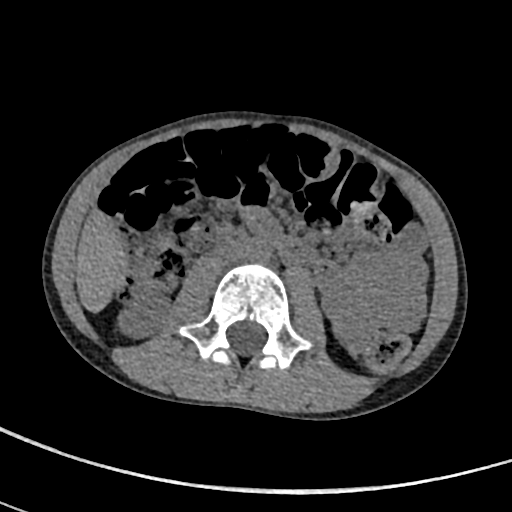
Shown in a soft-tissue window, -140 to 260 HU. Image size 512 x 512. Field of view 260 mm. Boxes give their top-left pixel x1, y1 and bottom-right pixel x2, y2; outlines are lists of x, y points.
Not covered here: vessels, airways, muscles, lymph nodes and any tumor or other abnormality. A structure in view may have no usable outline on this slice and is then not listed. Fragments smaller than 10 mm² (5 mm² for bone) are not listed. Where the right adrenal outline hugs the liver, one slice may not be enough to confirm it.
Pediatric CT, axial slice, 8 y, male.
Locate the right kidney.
At x1=117 y1=292 x2=171 y2=338.
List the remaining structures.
- Liver: outline [93, 210, 102, 217, 118, 238, 127, 262, 124, 277, 109, 302, 97, 313, 87, 311, 82, 305, 75, 279, 80, 235, 86, 218]
- Small intestine: outline [240, 124, 274, 125, 308, 132, 351, 148, 382, 171, 375, 201, 357, 204, 348, 215, 347, 222, 357, 236, 376, 244, 393, 242, 413, 221, 423, 226, 428, 240, 423, 259, 429, 268, 429, 278, 426, 283, 426, 316, 418, 330, 407, 333, 383, 329, 354, 359, 337, 340, 322, 309, 314, 277, 303, 267, 270, 261, 225, 265, 203, 254, 192, 260, 174, 243, 165, 243, 148, 256, 126, 254, 117, 233, 94, 205, 100, 190, 115, 170, 134, 152, 157, 140, 198, 128] with a hole [326, 201, 333, 203, 345, 217, 344, 227, 332, 237, 310, 232, 300, 219, 307, 204]
- Large intestine: outline [166, 245, 173, 245, 179, 248, 188, 258, 189, 270, 181, 285, 172, 294, 149, 290, 127, 303, 119, 305, 114, 297, 128, 275, 128, 259, 133, 256, 148, 258]; x1=302 y1=203 x2=344 y2=236; outline [386, 178, 393, 180, 405, 193, 412, 202, 415, 213, 410, 222, 393, 240, 387, 243, 376, 243, 357, 234, 351, 227, 349, 218, 357, 207, 374, 204, 378, 200, 383, 181]; x1=359 y1=330 x2=411 y2=376
- Bones: outline [246, 265, 266, 268, 281, 281, 287, 300, 289, 324, 299, 337, 310, 344, 306, 349, 299, 349, 284, 368, 277, 361, 273, 367, 261, 366, 265, 356, 262, 350, 269, 335, 256, 320, 238, 319, 226, 328, 228, 347, 217, 348, 226, 355, 226, 363, 209, 356, 202, 357, 196, 343, 180, 333, 186, 324, 198, 324, 208, 317, 223, 278, 231, 270]
- Skin surface: outline [229, 111, 274, 117, 307, 117, 336, 125, 411, 166, 443, 200, 463, 251, 467, 277, 466, 311, 450, 355, 436, 374, 413, 393, 371, 413, 329, 420, 296, 419, 238, 408, 167, 401, 134, 391, 106, 376, 82, 358, 59, 330, 44, 293, 42, 256, 54, 213, 72, 183, 93, 161, 124, 142, 180, 120]